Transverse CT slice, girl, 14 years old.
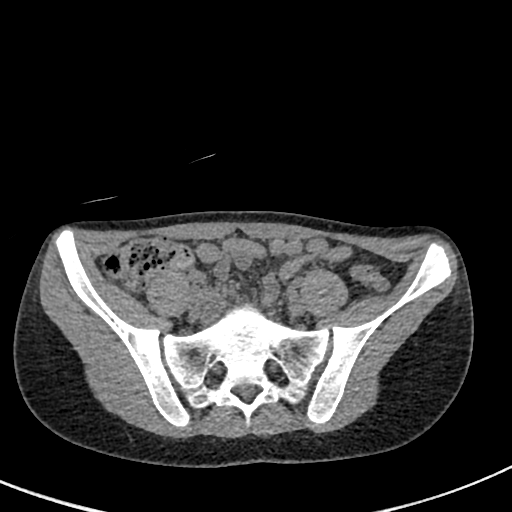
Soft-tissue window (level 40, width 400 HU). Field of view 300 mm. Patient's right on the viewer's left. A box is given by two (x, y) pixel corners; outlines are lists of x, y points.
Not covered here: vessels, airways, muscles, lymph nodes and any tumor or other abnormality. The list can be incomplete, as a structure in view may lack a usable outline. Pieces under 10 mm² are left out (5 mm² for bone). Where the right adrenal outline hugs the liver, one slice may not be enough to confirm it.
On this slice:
- Small intestine: outline (229, 238) (252, 240) (266, 248) (270, 240) (300, 240) (304, 253) (308, 251) (305, 245) (309, 239) (324, 238) (329, 248) (349, 244) (352, 253) (341, 262) (319, 259) (305, 264) (279, 289) (277, 298) (268, 304) (261, 303) (261, 278) (278, 270) (288, 255) (272, 255) (268, 252) (263, 259) (255, 258) (245, 271) (240, 271) (232, 263) (226, 280) (227, 295) (223, 311) (215, 320) (202, 325) (199, 321) (200, 313) (216, 282) (211, 274) (216, 262) (201, 262) (195, 248) (210, 242) (220, 249)
- Large intestine: outline (144, 236) (166, 236) (187, 245) (193, 252) (195, 263) (185, 271) (172, 269) (159, 271) (151, 277) (144, 291) (134, 293) (129, 291) (119, 280) (106, 277) (102, 273) (100, 265) (105, 256) (117, 246); (348, 263)-(390, 292)
- Skeleton: outline (65, 230) (72, 233) (77, 256) (89, 282) (111, 311) (135, 328) (159, 331) (160, 360) (173, 391) (188, 416) (185, 425) (175, 425) (164, 417) (153, 402) (145, 380) (122, 339) (72, 287) (56, 244) (56, 240); outline (241, 309) (256, 312) (291, 330) (314, 332) (326, 329) (328, 332) (323, 356) (304, 384) (302, 396) (295, 401) (280, 396) (275, 401) (260, 403) (250, 413) (248, 426) (245, 413) (236, 405) (207, 403) (192, 406) (188, 392) (168, 365) (164, 350) (167, 335) (184, 337) (196, 334) with a hole (269, 356) (287, 371) (288, 385) (276, 387) (265, 377) (262, 365) with a hole (214, 359) (221, 359) (228, 368) (226, 379) (215, 391) (207, 390) (201, 380) with a hole (250, 382) (258, 383) (263, 391) (247, 405) (229, 390) (235, 384); outline (432, 244) (443, 249) (448, 260) (449, 275) (405, 302) (380, 322) (358, 352) (342, 395) (330, 417) (320, 423) (311, 420) (308, 415) (309, 406) (334, 349) (333, 327) (360, 326) (374, 320) (396, 304) (416, 278)
- Outer skin contour: outline (214, 210) (290, 212) (365, 226) (422, 225) (448, 236) (458, 249) (467, 273) (473, 311) (473, 344) (461, 387) (442, 416) (413, 441) (382, 453) (312, 463) (249, 463) (225, 467) (173, 467) (121, 459) (76, 445) (47, 428) (26, 404) (13, 363) (13, 337) (20, 300) (46, 238) (58, 227) (77, 220) (131, 220)